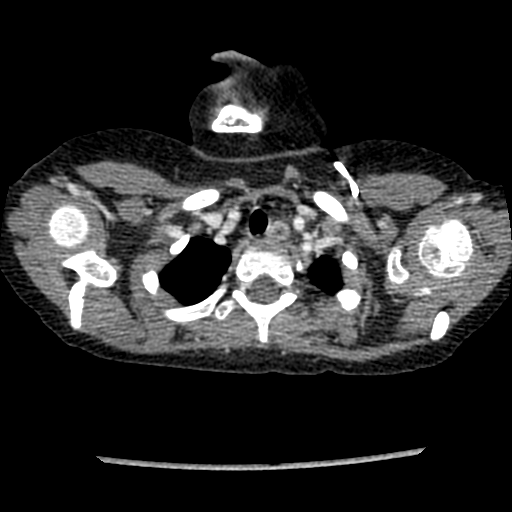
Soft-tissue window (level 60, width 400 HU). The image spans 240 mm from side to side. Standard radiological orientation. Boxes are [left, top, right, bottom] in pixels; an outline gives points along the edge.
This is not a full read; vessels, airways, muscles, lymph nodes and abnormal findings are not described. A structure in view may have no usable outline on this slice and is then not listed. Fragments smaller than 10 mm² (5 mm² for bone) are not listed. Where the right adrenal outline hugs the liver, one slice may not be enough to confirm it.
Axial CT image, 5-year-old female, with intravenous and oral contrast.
Anatomy:
| Label | Position |
|---|---|
| Right lung | outline 194,238 203,238 227,249 229,263 219,282 210,293 194,303 186,303 162,284 160,276; about 6.5 cm² on this slice |
| Spinal canal | [250, 275, 277, 304] |
| Esophagus | [262, 221, 290, 242] |
| Left lung | [311, 258, 340, 291]; about 1.6 cm² on this slice |
| Skeleton | [49, 206, 88, 246]; outline 89,250 94,251 98,257 105,260 113,267 116,278 107,286 99,286 87,281 85,283 84,294 82,296 83,305 80,316 81,323 79,327 75,328 71,323 71,311 68,296 72,286 82,280 74,269 63,265 63,262 72,256; [143, 271, 158, 293]; outline 222,286 225,290 218,298 213,309 208,315 189,321 177,321 172,319 167,314 172,309 192,306 203,301; [170, 235, 189, 254]; [184, 189, 217, 209]; [212, 105, 260, 132]; [215, 301, 232, 319]; outline 235,290 242,291 250,302 261,305 272,304 287,292 295,294 296,297 289,305 270,318 267,325 267,340 263,342 260,340 258,335 259,331 256,320 241,306 232,295; [236, 252, 293, 285]; outline 318,192 324,192 337,200 344,209 346,218 343,220 336,221 327,212 323,210 314,200 314,196; [338, 289, 359, 310]; [342, 251, 357, 269]; [387, 248, 408, 283]; [418, 220, 472, 277]; [431, 312, 449, 339] |
| Outer skin contour | outline 229,53 280,60 297,67 307,78 327,131 335,141 392,139 422,146 451,159 495,186 502,194 510,208 510,295 446,359 423,369 382,376 233,374 117,362 92,355 63,341 1,278 1,210 13,185 27,169 64,142 99,130 139,128 172,136 182,134 188,126 196,97 214,77 220,59 |